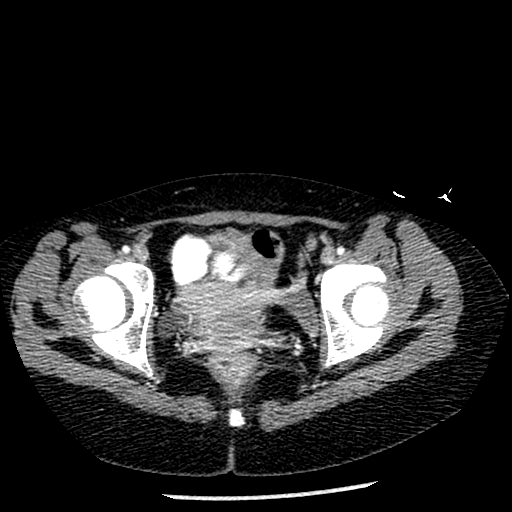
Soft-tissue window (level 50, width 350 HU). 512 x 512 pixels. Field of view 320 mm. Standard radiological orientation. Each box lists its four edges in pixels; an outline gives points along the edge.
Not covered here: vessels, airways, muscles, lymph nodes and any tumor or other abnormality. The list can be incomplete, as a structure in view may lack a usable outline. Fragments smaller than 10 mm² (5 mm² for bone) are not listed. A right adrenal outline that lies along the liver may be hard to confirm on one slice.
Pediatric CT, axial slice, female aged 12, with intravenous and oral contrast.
On this slice:
| Organ or tissue | Where |
|---|---|
| Right femoral head | left=72, top=276, right=125, bottom=331 |
| Gonads (ovaries) | left=157, top=310, right=186, bottom=338; outline (301, 285) (304, 285) (308, 288) (317, 312) (319, 333) (318, 335) (313, 337) (310, 337) (306, 333) (300, 322) (288, 309) (272, 301) (276, 289) |
| Small intestine | outline (186, 232) (204, 239) (213, 250) (222, 250) (235, 256) (249, 265) (253, 271) (244, 279) (235, 282) (204, 275) (188, 283) (177, 283) (172, 276) (171, 247) (173, 241) |
| Uterus and cervix | outline (205, 276) (228, 283) (262, 277) (268, 283) (273, 283) (273, 295) (260, 316) (267, 329) (262, 346) (233, 355) (208, 351) (195, 343) (187, 318) (173, 309) (171, 301) (176, 293) (176, 285) (187, 285) |
| Urinary bladder | outline (218, 228) (234, 228) (242, 231) (244, 235) (246, 250) (259, 266) (261, 271) (260, 274) (257, 274) (255, 272) (255, 269) (248, 262) (231, 251) (223, 247) (215, 248) (212, 246) (205, 236) (205, 234) |
| Rectum | left=206, top=352, right=261, bottom=389 |
| Large intestine | left=246, top=227, right=284, bottom=281; left=297, top=250, right=305, bottom=270; left=304, top=230, right=316, bottom=252 |
| Left femoral head | left=351, top=285, right=388, bottom=325 |
| Other bones | outline (129, 261) (145, 266) (151, 272) (153, 279) (150, 291) (151, 311) (145, 340) (146, 357) (154, 369) (151, 377) (145, 376) (134, 365) (107, 353) (92, 339) (93, 335) (106, 334) (119, 327) (132, 316) (134, 302) (131, 292) (121, 280) (105, 271) (110, 265); left=230, top=410, right=243, bottom=425; outline (339, 264) (372, 265) (381, 270) (382, 277) (380, 279) (365, 279) (352, 285) (343, 297) (341, 305) (356, 329) (368, 336) (378, 337) (378, 340) (365, 351) (351, 358) (326, 365) (328, 341) (321, 304) (324, 292) (323, 275) |
| Skin surface | outline (227, 172) (280, 174) (355, 190) (446, 226) (481, 253) (505, 287) (507, 304) (487, 363) (456, 412) (419, 435) (370, 457) (321, 471) (265, 478) (236, 475) (172, 477) (126, 469) (99, 457) (70, 431) (38, 389) (16, 345) (1, 297) (1, 240) (37, 222) (157, 184) |